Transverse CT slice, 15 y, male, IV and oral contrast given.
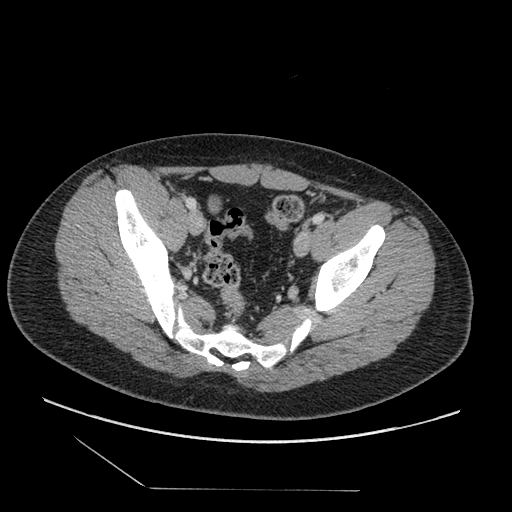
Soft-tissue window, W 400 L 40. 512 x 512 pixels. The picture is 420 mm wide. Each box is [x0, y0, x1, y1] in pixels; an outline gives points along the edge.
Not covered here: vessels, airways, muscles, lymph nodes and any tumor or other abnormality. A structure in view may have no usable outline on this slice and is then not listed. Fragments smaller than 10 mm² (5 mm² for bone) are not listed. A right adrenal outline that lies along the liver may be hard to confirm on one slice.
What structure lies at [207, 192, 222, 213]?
Small bowel.
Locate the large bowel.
Outline 233,205 240,206 245,210 245,220 254,234 251,241 245,236 236,241 227,238 222,245 225,252 232,253 241,272 238,288 244,299 244,306 240,317 235,321 229,317 219,290 202,278 205,267 202,257 209,249 204,239 206,223 211,218 222,218 227,209; [263, 193, 304, 232]; area 29.9 cm².
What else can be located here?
Bone: outline 125,189 131,193 140,215 167,252 168,271 174,286 171,297 174,311 172,337 158,321 133,262 121,242 115,196 119,190; outline 179,309 181,309 183,320 195,334 214,335 231,327 254,344 261,346 281,344 285,352 276,362 266,367 259,362 256,355 250,352 232,357 223,354 212,346 208,349 208,352 223,363 217,366 210,363 205,356 187,349 176,338 176,334 181,327 178,322; [232, 361, 249, 370]; outline 307,319 309,319 311,322 309,331 297,345 292,350 290,350 294,332; outline 375,225 382,228 385,236 363,281 335,307 330,310 317,309 315,289 320,268 334,256 353,247
Body surface (skin): outline 208,132 269,136 327,148 382,170 416,193 447,227 469,270 473,291 471,327 459,356 414,389 376,405 334,417 273,422 188,411 131,397 91,381 37,349 16,325 6,293 12,254 37,208 62,181 99,156 147,140